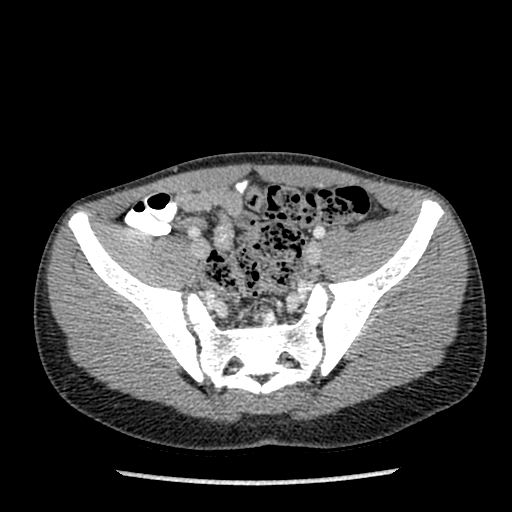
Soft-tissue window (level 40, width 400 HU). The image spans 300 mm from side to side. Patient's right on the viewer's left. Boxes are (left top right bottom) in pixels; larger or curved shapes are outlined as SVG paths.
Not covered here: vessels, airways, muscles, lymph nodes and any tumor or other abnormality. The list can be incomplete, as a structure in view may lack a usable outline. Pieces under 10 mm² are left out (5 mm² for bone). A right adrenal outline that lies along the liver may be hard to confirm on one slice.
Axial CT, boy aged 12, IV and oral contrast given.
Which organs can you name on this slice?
Small intestine and large intestine.
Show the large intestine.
Outline M140 199L143 200L147 209L153 216L158 220L166 222L170 225V231L168 233L150 234L131 226L125 221L124 218L129 209Z; outline M267 184L304 189L356 185L369 191L372 205L370 211L358 219L311 226L305 237L304 273L267 312L241 315L204 280L201 267L212 248L232 251L239 231L238 218L246 207L247 191L252 186L263 188Z.
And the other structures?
Small intestine: outline M245 179L248 181V185L243 194L242 211L235 222L231 221L233 242L230 251L216 246L213 239V230L219 220L217 214L221 205L216 203L207 210L186 211L177 204L174 222L187 217H198L207 223L202 229L189 227L181 231L175 229L171 223L155 216L144 199L154 192H167L174 195L202 192Z
Bones: outline M426 200L437 203L443 212L423 253L414 266L376 301L359 334L335 365L324 374L320 361L305 379L266 393L218 386L205 373L201 380L195 379L148 324L143 312L96 273L69 225L75 214L83 212L99 243L120 267L148 286L180 294L185 326L193 337L198 357L202 346L187 312L190 295L197 296L214 325L222 332L274 325L293 326L305 314L314 286L324 289L326 308L329 309L334 301L331 284L361 279L384 265L407 239Z with a hole M321 315L324 316L322 345L315 336V326Z with a hole M283 351L298 359L302 367L296 370L278 364L277 357Z with a hole M234 355L244 364L233 375L224 376L222 368Z with a hole M269 372L275 375L263 385L249 377L253 373Z; (477 256 484 257)
Skin surface: outline M249 151L295 152L328 158L383 176L422 184L450 203L467 232L475 255L485 256L477 259L486 304L485 359L477 382L463 399L385 439L343 450L272 446L202 451L167 447L129 437L76 411L59 395L38 354L33 301L40 259L60 216L85 196L164 168L205 156Z